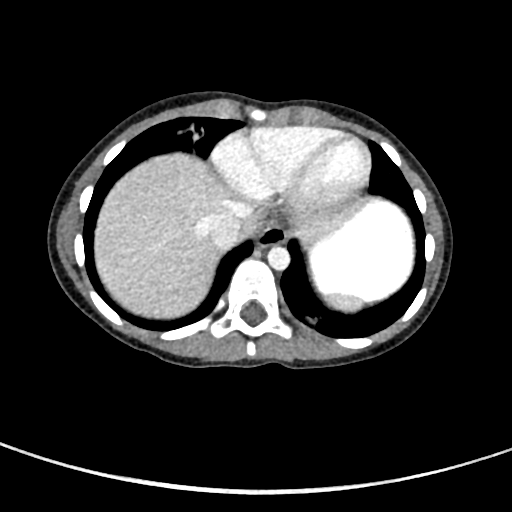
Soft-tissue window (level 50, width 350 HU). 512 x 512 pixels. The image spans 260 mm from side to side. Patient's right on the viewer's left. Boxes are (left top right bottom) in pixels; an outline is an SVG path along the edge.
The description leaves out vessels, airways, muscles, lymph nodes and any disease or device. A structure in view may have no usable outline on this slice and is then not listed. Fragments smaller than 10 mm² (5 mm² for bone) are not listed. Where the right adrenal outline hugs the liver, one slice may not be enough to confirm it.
Axial CT image, girl, 5 years old, with contrast.
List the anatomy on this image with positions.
- Spinal canal: (242 306 264 324)
- Right lung: outline M179 118L183 120L187 118L188 121L181 127L172 128L173 137L185 135L188 137L181 142L172 141L166 151L147 155L128 167L117 176L101 200L91 232V257L101 293L88 274L84 249V224L94 189L108 165L127 144L150 128Z; outline M246 243L250 244V252L244 255L233 266L229 278L227 280V284L217 296V300L214 305L203 316L194 319L192 315L202 306L212 292V289L216 283V277L218 275V271L222 261L233 250L239 248Z; outline M195 118L234 120L237 123V125L224 133L211 146V148L206 154H202L198 151L197 145L206 135V130L202 125L198 126L196 124V122L193 119Z
- Left lung: outline M373 143L397 167L419 211L423 227V278L407 308L388 325L368 335L335 337L321 330L324 318L320 310L312 314L304 310L295 314L290 308L291 303L284 296L282 276L294 259L289 248L292 241L301 257L309 291L319 306L326 312L344 318H355L393 298L410 281L418 262V236L412 216L399 201L371 190Z
- Heart: outline M265 126L321 127L354 136L364 144L369 154V172L363 188L339 209L318 217L279 216L250 205L219 179L210 160L215 147L225 137L241 130Z
- Esophagus: (257 226 286 245)
- Liver: outline M173 153L187 154L203 161L236 198L223 199L221 209L200 217L193 226L198 238L209 236L218 248L225 249L202 300L180 316L150 318L124 308L105 288L96 266L94 237L102 207L118 181L143 162Z; outline M253 212H260L264 214L265 217L249 235L238 241V233L242 222L249 214Z; outline M365 196L368 197L351 214L314 239L306 246L301 243L289 225L288 221L290 219L315 220L328 216Z
- Spleen: (324 295 369 312)
- Stomach: outline M373 197L395 205L409 222L413 236V262L409 275L392 294L376 301H364L346 293L319 294L308 260L311 244Z
- Skeleton: (74 234 84 265); (79 186 92 211); outline M91 292H94L116 313L121 321L120 324H117L107 318L97 308L91 298Z; (103 141 124 164); outline M204 319H207L209 321L207 323V326L203 329H199L190 335L171 340L164 339L161 336L166 332L194 324Z; outline M249 260L263 263L271 272L277 295L278 317L289 328V337L267 331L260 335H250L238 329H233L220 337H216L212 333L211 326L221 319L228 310V294L237 269L242 263Z with a hole M250 298H255L262 303L268 313L267 319L255 327H250L239 316L242 304Z; (247 342 255 355); (252 110 265 119); (337 338 371 348); (382 142 400 165); (402 289 425 320); (414 190 426 212); (425 234 434 260)
- Outer skin contour: outline M192 92H229L261 100H321L340 104L371 117L408 149L443 200L452 238L445 285L426 319L408 338L379 355L330 367H187L127 345L71 301L54 274L47 244L50 215L62 185L90 149L122 121L150 104Z